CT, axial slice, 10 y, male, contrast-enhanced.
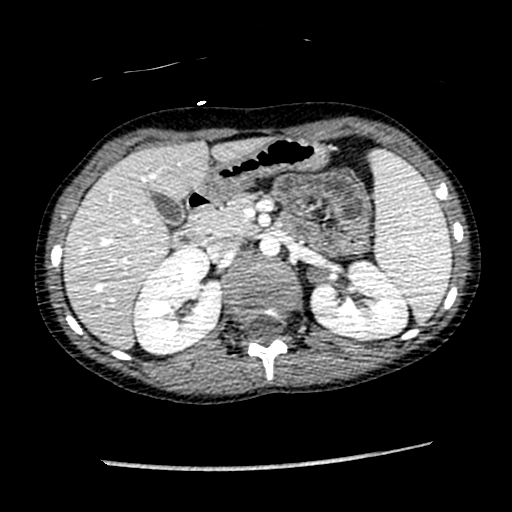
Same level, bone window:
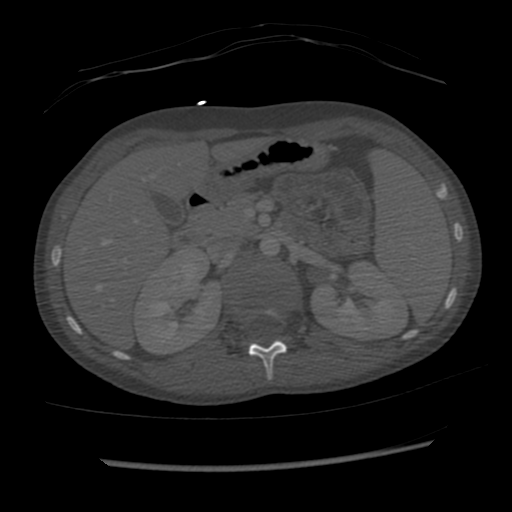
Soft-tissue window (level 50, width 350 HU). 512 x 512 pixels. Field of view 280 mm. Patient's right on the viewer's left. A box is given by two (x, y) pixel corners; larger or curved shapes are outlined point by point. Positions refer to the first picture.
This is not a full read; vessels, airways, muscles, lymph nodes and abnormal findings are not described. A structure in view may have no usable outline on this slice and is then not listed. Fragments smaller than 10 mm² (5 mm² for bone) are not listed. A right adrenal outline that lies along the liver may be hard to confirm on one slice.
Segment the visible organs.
Liver: outline (262, 137) (272, 139) (211, 168) (180, 200) (159, 188) (148, 191) (149, 204) (167, 230) (168, 251) (147, 273) (134, 297) (130, 313) (133, 344) (126, 349) (115, 348) (96, 337) (70, 305) (63, 281) (66, 235) (80, 203) (95, 181) (113, 165) (141, 150) (197, 140) (219, 143)
Right kidney: outline (186, 247) (200, 248) (209, 260) (208, 271) (201, 281) (216, 280) (221, 287) (217, 322) (185, 349) (168, 354) (150, 353) (140, 345) (134, 330) (136, 300) (153, 270) (168, 256)
Gallbladder: (150, 190)-(184, 225)
Duodenum: (172, 225)-(201, 249); (186, 191)-(212, 212)
Pancreas: (191, 195)-(256, 244)
Stomach: outline (286, 138) (322, 142) (329, 151) (329, 162) (316, 171) (293, 171) (251, 181) (219, 202) (213, 201) (198, 189) (226, 166) (273, 141)
Spinal canal: (245, 318)-(282, 346)
Small intestine: outline (338, 166) (349, 168) (362, 181) (371, 203) (369, 247) (363, 255) (349, 260) (325, 255) (286, 233) (278, 220) (283, 206) (271, 193) (275, 178) (296, 173) (322, 173)
Left kidney: outline (357, 260) (370, 260) (404, 298) (408, 322) (397, 335) (373, 341) (352, 339) (326, 329) (312, 314) (309, 298) (313, 287) (320, 283) (338, 288) (347, 286) (351, 281) (346, 268)
Spleen: outline (375, 147) (400, 156) (417, 171) (437, 200) (447, 225) (451, 249) (449, 281) (439, 305) (422, 324) (418, 323) (406, 298) (385, 275) (374, 256) (374, 184) (367, 153)
Bones: (51, 245)-(61, 265); (66, 316)-(82, 333); (112, 350)-(129, 359); outline (276, 339) (283, 342) (287, 347) (284, 353) (278, 353) (274, 357) (272, 364) (272, 377) (271, 379) (268, 379) (266, 375) (266, 368) (263, 364) (262, 359) (257, 355) (250, 355) (248, 353) (248, 348) (251, 343) (256, 343) (266, 348); (402, 329)-(417, 339); (436, 184)-(447, 199); (444, 287)-(457, 308); (453, 222)-(462, 241)
Skin surface: outline (305, 101) (356, 104) (392, 117) (431, 148) (458, 179) (477, 226) (481, 265) (475, 295) (449, 338) (420, 360) (354, 386) (311, 393) (274, 393) (217, 405) (192, 405) (133, 393) (99, 377) (74, 360) (51, 335) (40, 314) (34, 283) (34, 258) (45, 208) (56, 188) (84, 155) (120, 124) (159, 110) (198, 104) (259, 107)